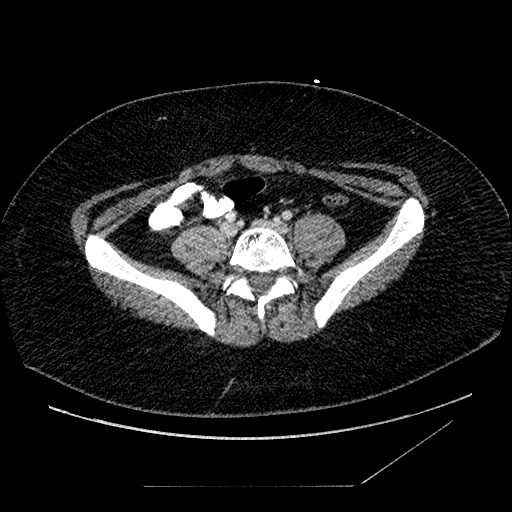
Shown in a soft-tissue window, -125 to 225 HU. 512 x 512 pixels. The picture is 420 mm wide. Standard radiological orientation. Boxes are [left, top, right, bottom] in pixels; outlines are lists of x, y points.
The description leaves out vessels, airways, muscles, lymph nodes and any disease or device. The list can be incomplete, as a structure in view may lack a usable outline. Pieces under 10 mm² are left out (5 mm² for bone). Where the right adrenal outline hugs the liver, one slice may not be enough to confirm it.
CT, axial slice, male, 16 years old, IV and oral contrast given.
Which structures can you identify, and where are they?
Small intestine: outline 189,181 195,181 201,184 216,197 226,196 233,204 230,208 216,217 206,219 204,214 203,195 198,192 189,197 179,206 178,210 182,218 182,223 166,230 159,230 152,227 149,224 152,213 176,188. The large intestine is at [222, 175, 266, 203]; [323, 193, 348, 207]. Skeleton at outline 91,236 102,239 124,261 139,272 159,280 170,280 190,291 212,313 214,318 213,332 210,334 201,329 185,310 165,296 91,265 86,256 86,242; [226, 279, 252, 299]; [230, 228, 293, 271]; outline 280,278 286,279 293,286 292,291 274,297 266,302 263,307 263,315 260,317 258,314 259,299 265,296; outline 410,199 417,201 421,207 423,213 421,230 365,273 348,290 325,322 319,325 315,316 315,309 334,280 343,271 367,259 380,247 392,231 402,207. Outer skin contour: outline 266,80 319,84 373,100 440,136 480,170 500,197 510,220 510,289 496,336 461,361 382,397 326,411 254,419 180,419 138,413 91,399 30,370 18,349 2,295 0,240 2,218 32,171 74,130 126,102 178,90.